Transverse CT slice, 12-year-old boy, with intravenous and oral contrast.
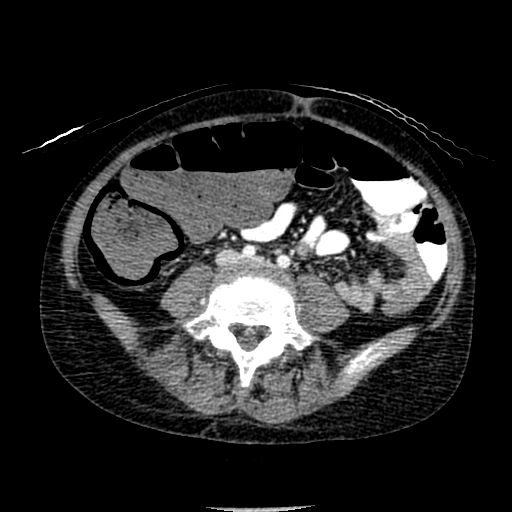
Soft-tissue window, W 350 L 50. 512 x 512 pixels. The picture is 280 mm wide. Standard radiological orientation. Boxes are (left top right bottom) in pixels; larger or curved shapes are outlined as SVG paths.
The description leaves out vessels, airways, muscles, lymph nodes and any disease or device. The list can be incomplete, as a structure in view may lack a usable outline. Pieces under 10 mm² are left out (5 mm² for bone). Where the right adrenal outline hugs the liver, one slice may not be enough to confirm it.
Anatomy:
| Structure | Location |
|---|---|
| Large intestine | outline M277 119L294 120L311 128L322 158L320 161H301L294 167L287 195L272 205L264 220L244 227L226 225L203 243L187 244L177 257L162 266L151 284L142 288L117 285L98 270L84 247L82 226L94 196L121 166L144 150L181 132L223 123Z; outline M418 294L422 295L419 305L413 311L401 317H390L381 308L382 305L394 304L397 302L408 300Z |
| Small intestine | outline M282 202H290L292 204L299 205L295 210L291 222L277 238L265 242H251L242 239L240 236L241 230L257 226L263 223Z; outline M320 124L335 127L382 148L415 176L433 201L445 236V265L442 275L419 292L397 301H376L367 311L353 309L338 297L335 285L347 280L360 282L382 250L371 241L372 214L352 182H343L335 189H318L301 186L294 180L296 169L301 164L308 161L318 165L328 163L318 139Z; outline M318 214L323 217L326 230L336 229L344 232L349 237L350 242L344 249L337 253L327 255H312L303 249L300 243V239L312 219Z |
| Skeleton | outline M242 278H259L284 290L293 302L297 323L310 337L309 342L299 349L287 343L280 353L269 357L254 370L246 385L242 383L240 369L232 352L214 345L208 335L204 339L195 338L188 325L206 310L211 294L218 287L229 286Z with a hole M235 321L248 325L264 324L271 333L255 349L247 352L238 345L228 329Z; (351 351 367 367) |
| Outer skin contour | outline M246 88L344 98L386 114L426 147L459 200L471 229L476 254L471 345L456 390L439 410L425 420L396 432L365 439L287 445L225 443L166 433L112 415L73 388L53 364L40 325V281L48 237L68 196L112 147L148 118L207 94Z |